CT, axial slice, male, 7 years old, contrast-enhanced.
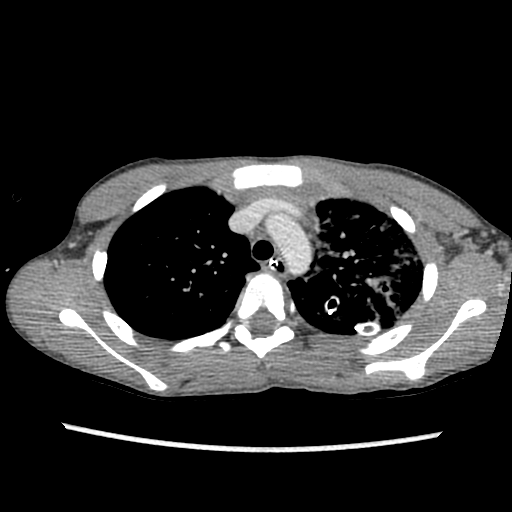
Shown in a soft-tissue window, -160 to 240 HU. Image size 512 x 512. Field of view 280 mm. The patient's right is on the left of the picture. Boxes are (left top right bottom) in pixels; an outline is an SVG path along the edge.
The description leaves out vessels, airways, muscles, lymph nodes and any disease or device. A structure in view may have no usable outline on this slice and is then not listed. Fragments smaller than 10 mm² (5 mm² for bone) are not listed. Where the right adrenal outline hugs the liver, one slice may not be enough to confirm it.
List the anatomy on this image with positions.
Spinal canal at (249 311 274 335). The right lung is at outline M196 186L212 190L232 205L227 225L248 240L249 254L257 268L245 275L235 304L219 327L183 339L152 337L131 327L110 301L104 287L108 246L118 228L136 212L168 192Z. The left lung is at outline M330 197L357 198L373 204L387 213L417 248L423 263L420 294L389 328H383L375 321H366L358 323L355 333L346 337L310 333L296 313L286 282L308 268L317 228L314 207L320 200Z. Thymus: outline M271 188L288 190L299 196L305 202V205L301 206L277 197H261L253 200H248L247 198L248 196L258 190Z. Esophagus at (268 256 288 275). The bones are at outline M63 309H72L75 311L91 330L107 346L123 358L149 372L162 382L165 385V387L163 389L151 388L145 378L136 369L111 354L86 330L77 326L65 325L59 318V314Z; (92 251 107 279); outline M104 312H109L117 316L128 325L130 328L131 337L135 343L134 344H129L121 340L115 334L105 320Z; (133 185 164 210); outline M228 323L229 327L227 331L211 345H197L187 351H179L174 348L179 343L185 340L219 330Z; (233 165 301 188); outline M244 324L252 340L256 338H266L272 336L278 328L283 326L288 327L293 332V337L273 347L267 351L262 357H260L254 351L239 341L235 336L236 326Z; (238 274 284 320); outline M403 325L409 326V331L393 347L378 354H367L364 352V350L367 349L382 333L394 328L397 329Z; outline M470 299H480L484 302L486 308L476 316L467 318L458 324L457 327L427 358L423 368L424 372L420 377L411 379L403 370H378L366 373L365 368L369 364L378 361L387 362L407 359L421 353L434 344L449 328L460 307Z; (391 207 415 231); (423 264 437 299). The skin surface is at outline M288 155L326 156L411 170L451 190L491 223L510 234V301L495 345L484 362L432 385L402 391L342 395L276 389L251 394L159 397L55 361L29 344L13 327L5 305L6 291L13 276L26 262L61 240L85 192L108 173L145 158Z.